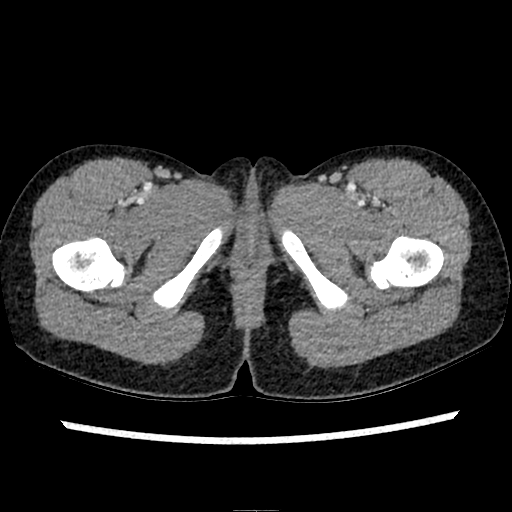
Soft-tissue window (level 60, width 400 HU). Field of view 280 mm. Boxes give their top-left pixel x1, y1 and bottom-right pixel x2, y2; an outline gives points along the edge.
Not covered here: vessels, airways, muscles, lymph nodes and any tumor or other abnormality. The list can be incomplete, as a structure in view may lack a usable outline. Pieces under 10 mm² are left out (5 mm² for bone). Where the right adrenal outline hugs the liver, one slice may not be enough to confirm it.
Pediatric CT, axial slice, 10 y, girl, IV contrast given.
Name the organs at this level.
Upper right femur and upper left femur.
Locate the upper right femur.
Outline [91, 238, 104, 240, 115, 259, 123, 266, 124, 276, 121, 285, 91, 290, 77, 289, 64, 282, 56, 273, 52, 262, 54, 251, 68, 243].
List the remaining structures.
- Upper left femur: outline [400, 236, 436, 244, 443, 255, 441, 267, 431, 279, 421, 285, 390, 285, 381, 288, 373, 280, 371, 269, 376, 262, 387, 254, 393, 241]
- Remaining bones: outline [217, 228, 221, 232, 219, 245, 195, 273, 180, 300, 172, 307, 162, 306, 156, 302, 153, 298, 154, 293, 184, 269, 192, 259, 204, 238]; outline [286, 231, 290, 231, 297, 236, 316, 269, 346, 294, 347, 299, 341, 306, 328, 308, 319, 300, 306, 275, 283, 245, 282, 237]
- Body surface (skin): outline [92, 144, 155, 150, 203, 171, 235, 158, 261, 157, 304, 171, 344, 152, 388, 144, 418, 146, 440, 154, 460, 168, 476, 186, 510, 257, 510, 298, 499, 328, 482, 348, 458, 363, 401, 387, 344, 401, 306, 403, 272, 399, 260, 393, 245, 378, 208, 399, 168, 401, 115, 393, 50, 371, 33, 361, 14, 337, 1, 298, 1, 225, 26, 184, 46, 163, 63, 152]